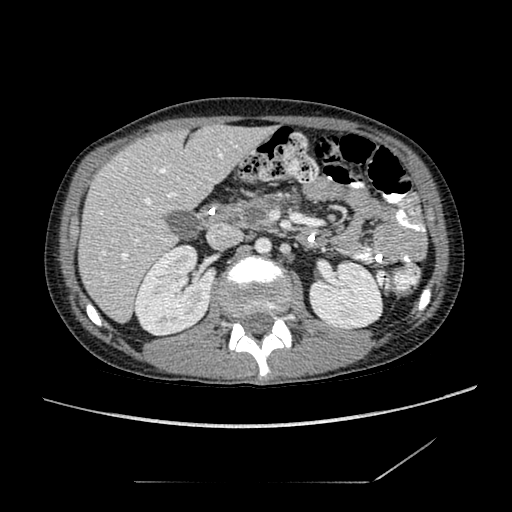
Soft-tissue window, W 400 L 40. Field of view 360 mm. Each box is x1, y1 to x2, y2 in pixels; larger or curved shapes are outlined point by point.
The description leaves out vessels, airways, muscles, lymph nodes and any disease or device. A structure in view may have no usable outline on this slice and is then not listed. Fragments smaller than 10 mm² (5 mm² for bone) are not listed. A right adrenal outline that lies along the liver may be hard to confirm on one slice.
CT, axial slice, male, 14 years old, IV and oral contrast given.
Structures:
| Organ or tissue | Where |
|---|---|
| Spinal canal | x1=244 y1=312 x2=271 y2=333 |
| Liver | outline [213, 124, 278, 127, 194, 207, 177, 208, 165, 214, 165, 226, 177, 241, 145, 270, 135, 293, 131, 314, 125, 322, 119, 322, 90, 296, 78, 266, 82, 215, 92, 180, 110, 159, 139, 140, 159, 132, 197, 130] |
| Gallbladder | x1=166 y1=210 x2=200 y2=239 |
| Pancreas | x1=240 y1=192 x2=284 y2=232 |
| Duodenum | x1=198 y1=204 x2=246 y2=228; x1=296 y1=228 x2=329 y2=249 |
| Small intestine | outline [329, 132, 349, 132, 372, 138, 388, 147, 399, 159, 421, 203, 428, 238, 428, 249, 423, 259, 371, 268, 333, 248, 332, 235, 347, 227, 354, 209, 343, 200, 308, 201, 301, 190, 301, 185, 314, 181, 322, 169, 310, 146] |
| Large intestine | outline [284, 125, 295, 128, 304, 134, 307, 141, 307, 153, 319, 169, 316, 177, 306, 182, 292, 179, 266, 181, 242, 181, 238, 179, 236, 168, 239, 163]; x1=376 y1=262 x2=422 y2=296 |
| Right kidney | outline [183, 245, 190, 245, 197, 253, 196, 264, 188, 274, 190, 284, 199, 279, 208, 268, 215, 268, 207, 308, 202, 317, 186, 329, 155, 335, 145, 330, 138, 321, 135, 309, 137, 293, 150, 268, 170, 250] |
| Left kidney | outline [344, 261, 358, 264, 370, 273, 377, 286, 382, 304, 381, 314, 376, 320, 354, 329, 343, 329, 328, 324, 315, 313, 310, 304, 309, 292, 312, 284, 320, 280, 337, 286, 339, 282, 337, 265] |
| Bones | x1=87 y1=305 x2=100 y2=324; x1=228 y1=257 x2=281 y2=283; outline [277, 319, 280, 319, 285, 324, 291, 337, 290, 345, 289, 347, 284, 345, 281, 348, 273, 349, 265, 359, 268, 371, 264, 375, 260, 375, 258, 363, 249, 352, 238, 352, 235, 349, 230, 348, 229, 343, 233, 325, 238, 323, 243, 328, 244, 334, 252, 339, 260, 349, 265, 337, 272, 332, 272, 328]; x1=419 y1=290 x2=429 y2=308 |
| Skin surface | outline [232, 96, 304, 100, 350, 110, 400, 132, 431, 158, 449, 188, 459, 217, 463, 237, 463, 272, 447, 316, 416, 349, 379, 367, 319, 381, 270, 387, 219, 387, 193, 381, 163, 381, 116, 369, 90, 353, 66, 326, 48, 290, 44, 248, 52, 205, 72, 162, 95, 141, 152, 112, 182, 102] |